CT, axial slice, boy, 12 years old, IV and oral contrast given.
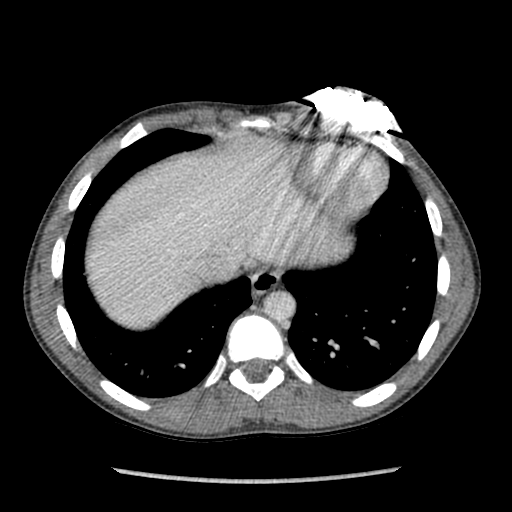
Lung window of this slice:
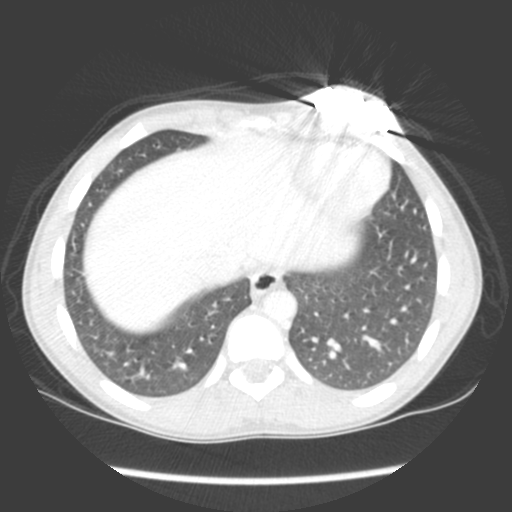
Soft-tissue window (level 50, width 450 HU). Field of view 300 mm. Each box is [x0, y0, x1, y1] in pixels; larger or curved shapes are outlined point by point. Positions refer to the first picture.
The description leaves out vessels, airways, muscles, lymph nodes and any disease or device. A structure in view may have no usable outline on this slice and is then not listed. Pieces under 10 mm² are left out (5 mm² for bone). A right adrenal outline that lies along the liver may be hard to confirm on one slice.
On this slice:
Right lung at outline 168,129 200,134 207,140 190,149 178,149 137,169 99,206 83,241 80,273 87,290 109,322 134,334 159,330 185,302 243,278 249,281 251,302 229,322 215,360 194,385 171,395 151,396 133,393 114,382 86,352 66,306 64,258 76,211 95,178 122,150 154,132 with a hole 177,360 183,361 187,368 173,368 with a hole 141,367 150,375 148,379 137,376. Liver at outline 243,134 270,137 291,149 289,165 295,187 320,216 351,236 347,253 336,261 318,265 256,263 200,287 148,327 133,329 120,325 98,301 86,270 88,243 100,214 126,184 147,170 172,160 209,152. Vertebral canal at [242, 359, 269, 380]. The esophagus is at [251, 269, 280, 294]. The left lung is at outline 393,161 403,168 417,192 431,231 436,261 431,315 415,350 388,377 368,387 340,389 315,377 296,356 288,332 298,310 298,302 283,278 291,272 336,270 354,258 360,246 362,224 390,186 with a hole 365,334 380,342 378,351 362,338 with a hole 330,337 341,348 333,359 327,355 329,347 326,342. Heart at outline 344,140 358,142 379,152 387,162 389,177 384,188 364,208 340,219 325,211 301,184 294,169 292,153 298,144 305,142. Bone at [51, 240, 63, 276]; outline 59,307 65,310 73,326 75,333 75,343 73,345 67,339 58,321 57,309; outline 87,175 89,177 89,184 87,189 77,205 72,209 68,205 70,195 80,180; outline 103,382 110,382 114,384 146,404 147,408 135,409 118,401 104,390 102,387; [122, 124, 145, 146]; [207, 357, 225, 384]; [228, 316, 283, 361]; outline 275,367 279,368 282,371 283,378 275,387 260,399 256,399 238,388 230,380 230,375 232,372 238,370 249,383 260,384 268,378; [242, 118, 269, 127]; [286, 355, 310, 381]; outline 383,384 392,384 395,388 393,392 386,398 373,405 367,406 359,406 354,403 354,401 360,396 366,394; outline 367,132 371,132 374,135 377,133 380,136 384,136 387,134 390,137 393,145 402,154 402,160 399,161 395,159 374,143 366,140 364,136; outline 435,322 438,324 438,330 435,339 426,354 420,358 418,356 420,343 428,328; [426, 201, 441, 234]; [438, 258, 449, 293]. The body surface (skin) is at outline 334,86 364,92 389,109 402,135 451,196 473,240 481,279 477,306 465,332 441,367 395,411 360,427 330,435 256,435 223,441 184,441 142,431 98,407 45,354 30,329 24,309 23,284 30,248 40,221 64,178 110,130 148,108 188,101 290,102.